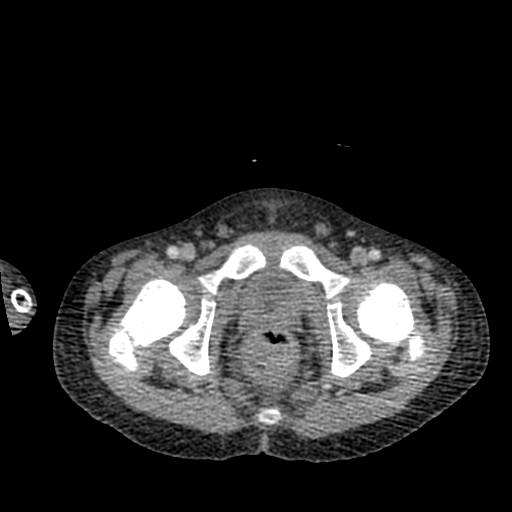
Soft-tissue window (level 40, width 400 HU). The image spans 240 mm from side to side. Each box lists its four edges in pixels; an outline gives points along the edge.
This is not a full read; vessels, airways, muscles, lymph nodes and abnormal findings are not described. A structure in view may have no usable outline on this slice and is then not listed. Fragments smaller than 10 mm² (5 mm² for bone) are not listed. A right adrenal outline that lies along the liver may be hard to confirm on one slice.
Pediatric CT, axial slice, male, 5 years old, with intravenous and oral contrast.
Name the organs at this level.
Right proximal femur, rectum, urinary bladder and left femoral head.
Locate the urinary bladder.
Outline (264, 274) (278, 274) (285, 277) (291, 283) (294, 293) (294, 303) (287, 311) (273, 315) (263, 315) (255, 313) (250, 309) (248, 304) (248, 292) (250, 286) (256, 278).
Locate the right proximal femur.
Outline (117, 332) (123, 332) (129, 338) (131, 351) (138, 365) (138, 367) (134, 371) (130, 371) (125, 368) (109, 352) (109, 341) (111, 337); outline (155, 279) (167, 280) (180, 291) (185, 302) (185, 313) (175, 329) (143, 347) (138, 347) (122, 325) (122, 321) (141, 288) (147, 282).
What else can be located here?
- Rectum: outline (264, 329) (284, 330) (297, 341) (299, 364) (295, 376) (287, 383) (280, 385) (260, 383) (252, 379) (243, 368) (242, 347) (246, 338) (252, 332)
- Left femoral head: outline (380, 284) (392, 284) (400, 287) (407, 297) (413, 316) (413, 328) (410, 334) (404, 339) (391, 344) (382, 343) (367, 336) (357, 317) (358, 308) (364, 296); left=409, top=335, right=424, bottom=360
- Other bones: outline (203, 299) (209, 302) (212, 301) (215, 305) (213, 307) (213, 318) (208, 340) (209, 371) (203, 375) (199, 375) (188, 369) (173, 355) (169, 346) (192, 325) (197, 323) (202, 312) (201, 303); outline (247, 245) (253, 246) (260, 251) (265, 258) (265, 264) (262, 267) (253, 270) (245, 277) (239, 279) (224, 276) (216, 286) (215, 293) (212, 293) (208, 290) (200, 280) (200, 278) (206, 274) (215, 273) (221, 269) (235, 250); left=260, top=409, right=281, bottom=424; outline (294, 246) (304, 246) (311, 250) (318, 261) (327, 270) (346, 278) (348, 281) (347, 283) (340, 291) (330, 297) (327, 297) (324, 284) (321, 281) (305, 280) (289, 269) (282, 267) (280, 262) (283, 253); outline (334, 300) (342, 304) (340, 307) (340, 318) (343, 323) (359, 339) (369, 346) (371, 352) (368, 359) (353, 372) (344, 377) (334, 374) (331, 370) (333, 356) (332, 339) (329, 318) (325, 312) (325, 307) (328, 302)
- Skin surface: outline (263, 187) (292, 189) (320, 197) (434, 251) (459, 268) (481, 300) (489, 332) (487, 360) (471, 388) (403, 439) (367, 455) (325, 462) (262, 455) (227, 459) (169, 456) (133, 442) (78, 406) (62, 387) (53, 359) (56, 314) (76, 272) (90, 258) (114, 244) (178, 222) (230, 194)